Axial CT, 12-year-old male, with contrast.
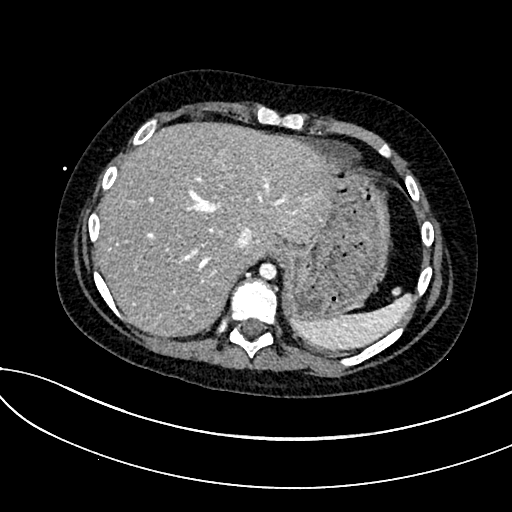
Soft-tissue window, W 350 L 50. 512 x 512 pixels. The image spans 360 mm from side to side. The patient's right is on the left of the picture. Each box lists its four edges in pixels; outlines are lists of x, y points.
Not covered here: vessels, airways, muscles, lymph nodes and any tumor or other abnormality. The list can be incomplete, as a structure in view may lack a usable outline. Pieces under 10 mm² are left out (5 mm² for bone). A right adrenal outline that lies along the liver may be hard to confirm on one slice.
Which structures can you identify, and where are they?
The spinal canal is at left=242, top=319, right=262, bottom=338. Heart at left=332, top=153, right=352, bottom=167. Liver at outline (200, 122) (240, 126) (266, 135) (288, 137) (303, 144) (328, 162) (332, 176) (331, 198) (325, 215) (306, 241) (281, 237) (240, 273) (225, 298) (221, 312) (210, 326) (190, 335) (161, 336) (131, 322) (106, 283) (96, 256) (100, 210) (118, 179) (122, 164) (133, 151) (162, 128). The spleen is at outline (397, 286) (402, 290) (400, 296) (406, 293) (413, 295) (407, 311) (386, 333) (359, 348) (350, 350) (324, 348) (304, 337) (290, 321) (290, 318) (313, 321) (343, 314) (372, 312) (399, 297) (391, 293). The stomach is at outline (339, 168) (369, 177) (385, 199) (389, 221) (385, 265) (370, 294) (355, 308) (318, 319) (294, 318) (283, 309) (283, 268) (271, 250) (282, 238) (306, 244) (315, 236) (330, 210) (334, 171). Bones: left=88, top=214, right=99, bottom=240; outline (94, 273) (97, 273) (106, 285) (112, 297) (114, 306) (119, 315) (117, 315) (114, 312) (100, 293) (94, 280); left=102, top=167, right=116, bottom=189; outline (152, 121) (154, 121) (155, 125) (155, 129) (152, 134) (142, 143) (135, 144) (134, 137) (138, 131) (144, 125); outline (234, 329) (236, 329) (241, 336) (250, 343) (257, 341) (261, 336) (267, 333) (270, 334) (272, 342) (260, 347) (250, 357) (247, 351) (242, 346) (230, 339) (230, 334); left=232, top=281, right=275, bottom=322; left=258, top=108, right=278, bottom=123; left=284, top=114, right=302, bottom=127; outline (400, 328) (401, 333) (398, 338) (377, 353) (358, 363) (354, 363) (351, 365) (346, 365) (342, 362) (347, 358) (349, 359) (359, 355) (365, 349) (383, 339) (393, 331); left=380, top=145, right=388, bottom=155; left=406, top=176, right=419, bottom=200; left=418, top=268, right=431, bottom=294; left=421, top=222, right=433, bottom=245. Skin surface: outline (199, 69) (225, 70) (286, 84) (366, 92) (403, 108) (433, 135) (465, 192) (477, 240) (477, 275) (467, 319) (452, 347) (433, 367) (411, 381) (378, 391) (322, 399) (275, 399) (225, 390) (212, 391) (136, 367) (95, 343) (73, 323) (60, 300) (54, 266) (58, 212) (70, 173) (98, 131) (129, 99) (166, 76).